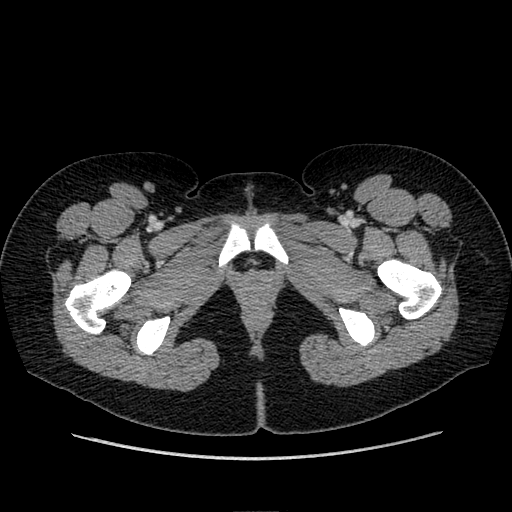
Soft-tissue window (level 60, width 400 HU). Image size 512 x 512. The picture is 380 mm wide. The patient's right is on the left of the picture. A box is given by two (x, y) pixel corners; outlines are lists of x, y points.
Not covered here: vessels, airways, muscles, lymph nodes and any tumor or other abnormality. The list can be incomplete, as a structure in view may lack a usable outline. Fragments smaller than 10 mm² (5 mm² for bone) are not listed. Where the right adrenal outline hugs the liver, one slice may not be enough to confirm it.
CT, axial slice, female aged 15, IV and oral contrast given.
On this slice:
| Organ or tissue | Where |
|---|---|
| Upper right femur | outline (111, 271) (126, 273) (129, 276) (130, 284) (117, 301) (96, 312) (96, 315) (105, 321) (105, 325) (101, 332) (94, 334) (83, 329) (74, 320) (65, 303) (73, 288) (90, 282) |
| Upper left femur | outline (390, 259) (399, 260) (418, 270) (430, 273) (441, 288) (435, 302) (421, 316) (415, 319) (408, 319) (399, 310) (399, 305) (402, 302) (406, 303) (409, 298) (389, 288) (378, 275) (377, 270) (380, 264) |
| Remaining bones | outline (167, 316) (169, 317) (170, 321) (162, 342) (150, 354) (141, 351) (137, 346) (136, 341) (137, 334) (142, 326) (148, 320) (160, 319); outline (233, 225) (236, 225) (245, 230) (249, 242) (249, 249) (244, 249) (238, 252) (224, 264) (220, 265) (219, 257); outline (266, 224) (274, 233) (288, 257) (286, 263) (279, 260) (275, 256) (263, 249) (255, 248) (256, 234) (259, 228); outline (340, 308) (356, 312) (363, 312) (366, 315) (374, 326) (374, 337) (371, 341) (365, 345) (362, 345) (353, 339) (349, 334) (339, 313) |
| Body surface (skin) | outline (350, 144) (394, 144) (434, 154) (466, 176) (492, 209) (510, 244) (510, 292) (493, 349) (483, 364) (408, 405) (350, 427) (291, 435) (258, 431) (227, 437) (175, 433) (133, 423) (83, 401) (29, 371) (18, 349) (2, 297) (0, 252) (25, 203) (57, 171) (92, 156) (157, 152) (182, 160) (204, 180) (238, 172) (274, 172) (295, 177) (319, 154) |